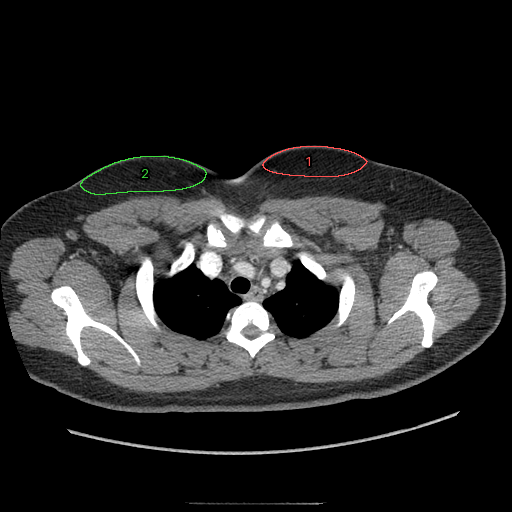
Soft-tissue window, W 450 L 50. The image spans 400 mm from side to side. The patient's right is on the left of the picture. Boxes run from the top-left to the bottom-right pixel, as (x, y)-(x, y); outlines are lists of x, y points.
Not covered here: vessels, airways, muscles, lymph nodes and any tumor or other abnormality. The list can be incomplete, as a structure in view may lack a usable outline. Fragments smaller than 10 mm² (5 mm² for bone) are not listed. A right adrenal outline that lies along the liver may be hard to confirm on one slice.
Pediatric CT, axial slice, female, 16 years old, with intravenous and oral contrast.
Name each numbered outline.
1: left breast
2: right breast
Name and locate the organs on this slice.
| Organ or tissue | Where |
|---|---|
| Right breast | outline (140, 156) (168, 156) (183, 159) (203, 168) (206, 174) (201, 182) (175, 190) (94, 194) (80, 186) (84, 178) (101, 168) (120, 160); 22.1 cm² |
| Right lung | outline (190, 266) (194, 266) (210, 280) (220, 280) (240, 300) (238, 304) (227, 310) (219, 330) (204, 339) (169, 327) (154, 306) (156, 285) (171, 280); 24.9 cm² |
| Spinal canal | outline (250, 325) (258, 328) (259, 334) (256, 337) (248, 338) (243, 335) (242, 330) (246, 326) |
| Esophagus | (249, 287)-(263, 300) |
| Left breast | outline (300, 146) (340, 148) (354, 152) (367, 161) (360, 169) (338, 176) (289, 175) (272, 172) (263, 167) (263, 162) (271, 155) (288, 148); 15.6 cm² |
| Left lung | outline (297, 262) (337, 293) (337, 308) (333, 316) (324, 325) (303, 337) (285, 333) (278, 326) (274, 316) (264, 306) (266, 299) (280, 292) (286, 286) (286, 278); 20.5 cm² |
| Bones | outline (63, 286) (68, 286) (73, 290) (78, 297) (83, 310) (91, 319) (112, 329) (133, 350) (139, 359) (139, 363) (122, 342) (111, 334) (93, 326) (84, 326) (80, 331) (81, 350) (90, 361) (86, 365) (83, 365) (78, 361) (77, 350) (66, 333) (65, 329) (68, 320) (65, 310) (54, 303) (51, 297) (51, 294) (55, 289); outline (146, 261) (151, 266) (153, 276) (151, 302) (152, 317) (155, 323) (154, 326) (148, 319) (136, 291) (137, 275) (144, 267) (144, 263); outline (186, 244) (190, 244) (193, 248) (192, 260) (187, 266) (173, 274) (172, 266) (183, 255) (186, 249); outline (210, 225) (212, 225) (216, 230) (219, 230) (221, 232) (224, 238) (222, 241) (225, 245) (215, 245) (208, 241) (207, 232) (208, 227); outline (223, 215) (233, 216) (241, 220) (243, 224) (235, 232) (233, 232) (223, 222) (221, 217); outline (248, 302) (255, 302) (259, 304) (266, 312) (268, 326) (266, 329) (261, 329) (252, 321) (249, 321) (239, 333) (248, 340) (259, 338) (268, 333) (271, 333) (274, 336) (273, 339) (262, 346) (253, 356) (251, 356) (245, 348) (229, 341) (227, 338) (228, 332) (231, 329) (232, 316) (234, 312) (241, 305); (249, 218)-(263, 233); outline (275, 223) (277, 223) (290, 237) (292, 242) (290, 246) (277, 247) (265, 246) (263, 244) (263, 237); outline (303, 254) (305, 254) (311, 260) (314, 261) (323, 270) (324, 275) (322, 277) (319, 277) (302, 263) (300, 256); outline (345, 276) (348, 277) (353, 283) (354, 301) (347, 317) (342, 323) (338, 324) (340, 322) (340, 292) (345, 285); outline (425, 271) (432, 272) (437, 278) (436, 284) (428, 292) (426, 298) (426, 301) (435, 316) (432, 331) (432, 342) (427, 347) (423, 346) (421, 343) (424, 329) (422, 327) (423, 323) (415, 312) (407, 310) (393, 321) (389, 322) (390, 318) (405, 303) (410, 293) (411, 283) (414, 277) (417, 274) |
| Skin surface | outline (304, 145) (342, 148) (424, 174) (469, 202) (496, 238) (505, 266) (503, 314) (492, 333) (477, 348) (436, 375) (395, 393) (273, 411) (120, 411) (71, 397) (37, 381) (30, 374) (14, 338) (1, 291) (1, 227) (19, 208) (45, 194) (66, 188) (103, 166) (135, 156) (175, 156) (224, 176) (235, 177) (279, 150) |